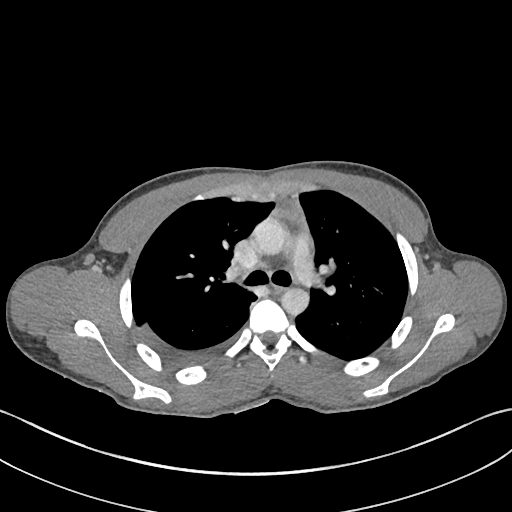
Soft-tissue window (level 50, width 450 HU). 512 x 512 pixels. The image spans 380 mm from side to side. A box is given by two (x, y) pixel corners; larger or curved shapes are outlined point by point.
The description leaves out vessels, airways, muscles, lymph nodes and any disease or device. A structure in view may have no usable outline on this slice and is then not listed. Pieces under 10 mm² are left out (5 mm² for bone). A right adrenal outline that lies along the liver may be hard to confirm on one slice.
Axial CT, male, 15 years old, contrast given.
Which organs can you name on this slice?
Spinal canal, right lung, left lung, thymus and esophagus.
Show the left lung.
Outline (321, 190) (336, 192) (371, 215) (395, 241) (407, 276) (407, 294) (399, 322) (381, 344) (354, 359) (343, 359) (317, 347) (296, 326) (296, 319) (310, 306) (312, 290) (320, 290) (329, 296) (336, 293) (336, 287) (327, 283) (337, 269) (336, 262) (330, 256) (326, 263) (316, 263) (314, 238) (300, 203) (301, 194).
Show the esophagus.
At (267, 283)-(283, 293).
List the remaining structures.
- Spinal canal: (262, 331)-(276, 344)
- Right lung: outline (214, 198) (272, 204) (250, 233) (233, 244) (231, 258) (222, 272) (224, 278) (220, 280) (223, 284) (236, 284) (253, 294) (255, 299) (249, 303) (243, 324) (226, 339) (207, 347) (185, 349) (165, 341) (146, 321) (137, 323) (132, 311) (132, 277) (146, 243) (169, 216) (191, 202) with a hole (224, 237) (230, 244) (229, 250) (221, 246) with a hole (188, 271) (194, 275) (193, 278) (175, 278) with a hole (208, 283) (212, 285) (205, 292) (203, 289)
- Thymus: outline (281, 198) (293, 198) (298, 201) (305, 218) (306, 227) (303, 227) (290, 219) (272, 213) (278, 201)
- Bones: outline (81, 319) (90, 321) (97, 328) (104, 345) (110, 355) (128, 373) (141, 382) (165, 390) (171, 400) (166, 403) (160, 398) (153, 396) (141, 397) (138, 399) (134, 398) (134, 385) (129, 378) (112, 361) (102, 344) (93, 337) (79, 336) (75, 332) (74, 326) (76, 322); (119, 280)-(131, 326); outline (138, 344) (146, 345) (157, 354) (160, 360) (160, 370) (158, 371) (153, 369) (142, 359) (137, 350); (176, 366)-(205, 384); (192, 196)-(203, 201); outline (246, 329) (248, 329) (251, 332) (251, 335) (245, 345) (232, 356) (227, 355) (227, 351) (240, 338) (243, 331); outline (265, 299) (274, 302) (282, 310) (288, 323) (294, 326) (299, 335) (314, 348) (313, 351) (308, 351) (304, 349) (288, 334) (287, 328) (278, 332) (272, 330) (255, 332) (250, 327) (250, 315) (253, 305); outline (283, 334) (290, 341) (290, 344) (273, 367) (273, 369) (271, 370) (264, 360) (253, 351) (250, 347) (250, 344) (254, 336) (257, 336) (265, 347) (262, 351) (270, 356) (278, 351) (276, 344); (300, 356)-(304, 361); (344, 357)-(378, 376); outline (446, 313) (451, 314) (454, 318) (454, 324) (452, 328) (448, 331) (436, 334) (430, 340) (427, 347) (421, 355) (411, 365) (391, 379) (388, 384) (388, 390) (386, 393) (366, 396) (364, 394) (365, 391) (381, 385) (391, 375) (402, 368) (420, 352) (430, 338) (438, 318); outline (405, 317) (409, 317) (411, 319) (410, 329) (404, 340) (397, 347) (394, 348) (392, 347) (392, 335) (400, 322); outline (398, 234) (401, 235) (409, 244) (416, 259) (418, 281) (417, 287) (413, 293) (411, 292) (404, 258) (402, 256) (402, 252) (398, 244)
- Skin surface: outline (323, 160) (363, 164) (402, 181) (422, 201) (433, 231) (444, 246) (479, 258) (497, 273) (505, 290) (507, 308) (497, 335) (482, 353) (426, 387) (368, 409) (327, 413) (276, 399) (235, 413) (190, 417) (125, 407) (104, 393) (32, 360) (12, 339) (6, 320) (6, 305) (17, 278) (36, 264) (67, 256) (79, 249) (107, 211) (137, 186) (164, 174) (192, 168) (217, 166) (267, 170)